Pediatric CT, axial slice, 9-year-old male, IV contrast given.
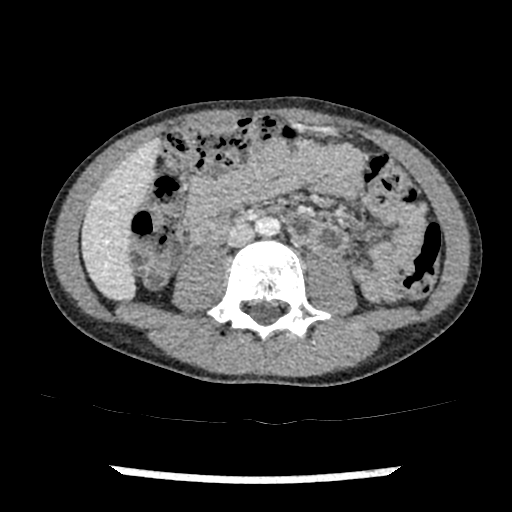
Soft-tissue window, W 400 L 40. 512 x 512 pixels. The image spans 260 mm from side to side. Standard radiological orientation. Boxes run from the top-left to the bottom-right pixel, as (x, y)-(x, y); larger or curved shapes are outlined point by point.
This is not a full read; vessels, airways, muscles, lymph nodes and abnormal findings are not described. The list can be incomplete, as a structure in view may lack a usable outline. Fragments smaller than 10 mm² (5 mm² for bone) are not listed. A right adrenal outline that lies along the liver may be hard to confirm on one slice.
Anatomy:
- Liver: outline (154, 138) (158, 139) (159, 146) (149, 185) (128, 219) (127, 251) (134, 293) (127, 299) (113, 299) (96, 286) (84, 262) (82, 233) (86, 212) (108, 176) (138, 148); area 16.8 cm²
- Gallbladder: (165, 156)-(177, 171)
- Small bowel: outline (274, 141) (297, 148) (314, 142) (349, 144) (364, 157) (363, 189) (374, 204) (381, 207) (396, 203) (415, 205) (421, 201) (427, 204) (417, 251) (399, 274) (401, 296) (398, 300) (376, 302) (366, 298) (352, 275) (354, 264) (372, 265) (369, 246) (379, 241) (389, 242) (391, 232) (400, 225) (385, 225) (359, 197) (346, 199) (301, 187) (235, 210) (222, 243) (190, 239) (185, 221) (189, 177) (201, 176) (211, 168) (242, 168) (250, 163) (260, 146); outline (272, 205) (280, 205) (294, 212) (329, 222) (340, 227) (348, 236) (347, 245) (339, 252) (326, 252) (307, 244) (298, 243) (280, 217) (276, 213) (267, 211) (267, 207); area 41.0 cm²
- Large bowel: outline (249, 115) (277, 116) (294, 127) (298, 135) (293, 140) (274, 139) (258, 145) (249, 162) (240, 167) (210, 165) (202, 173) (184, 170) (179, 174) (181, 191) (178, 207) (185, 250) (163, 286) (151, 289) (132, 266) (129, 226) (132, 214) (150, 189) (156, 156) (166, 132) (190, 123) (221, 122) with a hole (169, 153) (179, 163) (174, 173) (164, 166) (165, 156); (364, 151)-(417, 205); outline (430, 220) (436, 220) (442, 229) (442, 242) (437, 275) (430, 291) (422, 298) (413, 299) (407, 297) (402, 292) (400, 277) (405, 266) (418, 254) (424, 227); area 36.9 cm²
- Bone: outline (262, 241) (277, 242) (296, 255) (302, 270) (307, 303) (330, 315) (310, 323) (300, 336) (287, 328) (278, 328) (263, 338) (255, 329) (235, 328) (230, 319) (220, 322) (209, 313) (225, 295) (229, 269) (236, 255) (246, 246) with a hole (264, 296) (268, 300) (276, 298) (286, 301) (291, 306) (287, 314) (269, 326) (257, 324) (239, 309) (241, 300)
- Body surface (skin): outline (281, 96) (325, 100) (381, 118) (419, 141) (450, 172) (469, 202) (481, 241) (477, 284) (455, 321) (401, 361) (360, 379) (326, 386) (205, 381) (116, 351) (72, 324) (56, 305) (46, 284) (42, 267) (42, 237) (52, 204) (77, 166) (119, 131) (162, 110) (202, 101)